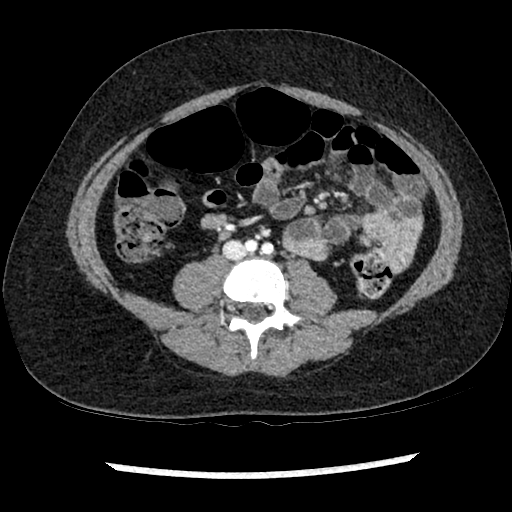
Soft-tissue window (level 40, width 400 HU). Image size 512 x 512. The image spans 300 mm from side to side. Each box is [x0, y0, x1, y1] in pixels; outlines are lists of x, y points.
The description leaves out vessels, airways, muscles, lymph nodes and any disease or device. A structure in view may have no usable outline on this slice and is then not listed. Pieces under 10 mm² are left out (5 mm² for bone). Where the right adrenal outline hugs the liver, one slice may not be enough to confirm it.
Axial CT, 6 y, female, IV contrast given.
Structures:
The small intestine is at [202, 187, 227, 208]; outline 319,107 373,125 400,146 423,171 429,190 423,203 424,227 413,261 404,272 396,273 381,248 358,241 333,249 325,260 312,260 290,253 281,244 284,221 251,198 251,187 236,185 234,171 240,164 257,163 297,142 309,129 314,110. Large intestine: outline 134,158 143,158 150,164 149,180 153,185 164,176 178,179 181,182 179,194 186,204 183,221 169,232 159,256 139,264 126,263 115,254 112,224 116,178; outline 262,85 294,96 311,108 307,128 290,144 261,147 247,141 241,161 218,174 171,169 156,163 145,152 144,137 149,131 210,103 222,102 231,107 238,94; [349, 248, 393, 300]. Bones at outline 252,259 267,261 279,270 286,291 282,305 290,314 299,318 291,325 285,322 281,329 273,326 266,328 258,338 257,352 253,358 246,331 243,328 231,330 229,328 230,322 233,318 238,318 256,324 273,315 276,308 272,303 262,301 234,300 224,291 226,281 233,269 239,263. The skin surface is at outline 235,28 320,32 379,52 406,69 437,98 475,150 510,225 510,297 489,349 452,383 404,403 341,415 152,420 115,417 81,409 46,389 27,368 1,297 1,271 24,210 66,132 92,94 117,69 139,54 189,34.